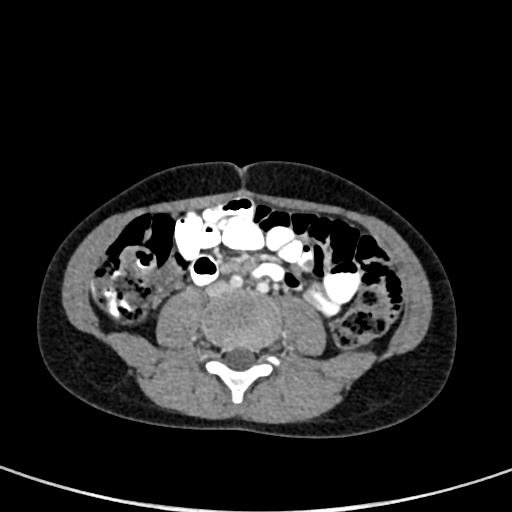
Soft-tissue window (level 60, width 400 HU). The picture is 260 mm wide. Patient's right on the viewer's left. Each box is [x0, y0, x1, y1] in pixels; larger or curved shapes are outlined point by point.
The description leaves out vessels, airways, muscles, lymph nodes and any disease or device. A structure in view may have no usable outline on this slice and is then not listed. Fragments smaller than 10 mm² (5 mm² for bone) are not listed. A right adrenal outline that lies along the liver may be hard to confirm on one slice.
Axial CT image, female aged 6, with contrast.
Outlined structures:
Small intestine: outline 237,196 278,208 330,214 371,233 390,254 401,277 403,302 398,318 388,328 388,308 380,290 374,286 363,287 342,305 336,315 326,318 302,296 267,277 250,278 235,274 208,285 195,285 190,277 193,260 182,254 176,242 176,223 187,209 213,206. Large intestine: outline 155,210 175,215 175,243 182,256 191,263 178,284 158,288 151,293 148,315 142,323 123,325 111,320 95,304 90,293 90,276 104,250 126,224 140,213; outline 369,287 376,288 383,298 387,309 387,329 377,339 363,347 350,351 341,350 332,338 330,332 332,323 348,310 361,290. Skeleton: outline 211,361 217,361 235,372 243,372 255,365 260,364 269,364 272,367 272,369 267,375 258,376 253,380 244,390 241,397 241,401 236,403 232,400 232,391 228,385 218,374 211,373 206,368 206,364; [270, 358, 277, 363]. Outer skin contour at outline 210,161 239,164 286,161 327,170 383,201 420,233 445,270 456,316 452,366 443,387 429,404 399,423 369,433 346,437 284,437 238,430 174,428 132,421 89,405 53,377 40,352 37,314 44,276 60,244 85,217 140,180 174,166.